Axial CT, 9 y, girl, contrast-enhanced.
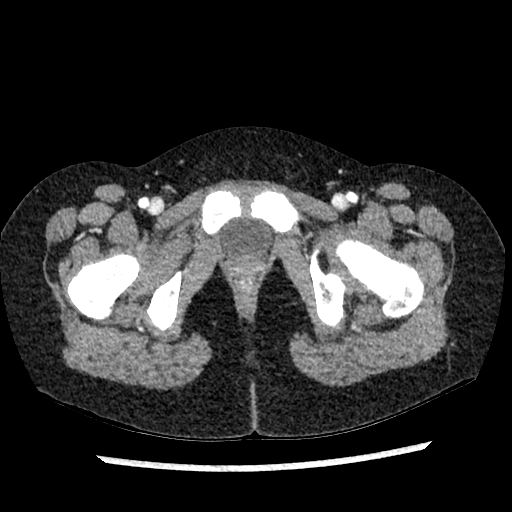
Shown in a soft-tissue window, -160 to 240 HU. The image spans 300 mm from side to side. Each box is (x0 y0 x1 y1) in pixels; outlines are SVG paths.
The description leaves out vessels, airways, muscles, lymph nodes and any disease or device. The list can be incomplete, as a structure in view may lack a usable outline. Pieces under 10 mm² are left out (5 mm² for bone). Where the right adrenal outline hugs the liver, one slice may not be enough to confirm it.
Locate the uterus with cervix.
At (232 261 263 273).
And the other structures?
Upper right femur: outline M124 254L132 257L137 262L138 268L135 277L115 298L107 317L96 319L86 315L74 304L68 293L70 282L84 267Z
Bladder: (219 216 271 263)
Rectum: (237 277 252 301)
Upper left femur: outline M347 239L359 241L383 256L411 268L423 285L421 299L416 306L400 316L387 315L383 310L386 299L353 274L336 255L337 245Z
Remaining bones: (147 272 181 330); (202 191 241 233); (250 191 297 232); outline M316 250L317 252L315 254V259L319 269L325 275L331 273L338 276L345 287L343 292L342 316L335 325L324 323L317 314L315 304L316 299L313 292L312 278L309 271L311 257Z
Body surface (skin): outline M238 126L269 127L299 134L366 164L402 163L427 168L456 182L479 204L501 241L503 274L491 337L481 364L472 377L417 407L352 431L307 439L251 435L227 441H191L150 435L64 405L38 387L22 358L1 298V227L19 203L43 179L68 166L89 161L133 166L196 136Z